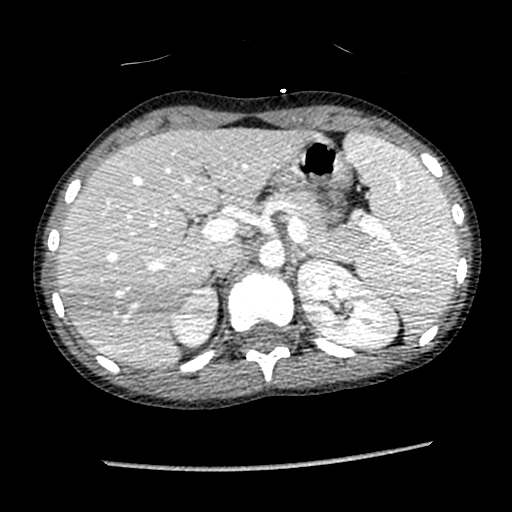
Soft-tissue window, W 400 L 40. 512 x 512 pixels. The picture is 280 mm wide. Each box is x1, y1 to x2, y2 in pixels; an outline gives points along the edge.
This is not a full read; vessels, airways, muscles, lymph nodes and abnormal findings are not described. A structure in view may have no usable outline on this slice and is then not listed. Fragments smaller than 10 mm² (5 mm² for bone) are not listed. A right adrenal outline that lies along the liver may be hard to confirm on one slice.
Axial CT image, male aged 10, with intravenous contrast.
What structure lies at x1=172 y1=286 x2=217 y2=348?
Right kidney.
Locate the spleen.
Outline [350, 131, 382, 138, 406, 150, 438, 182, 450, 206, 458, 246, 453, 294, 442, 316, 413, 343, 405, 342, 404, 325, 397, 310, 365, 284, 355, 271, 357, 259, 376, 241, 379, 231, 370, 210, 367, 188, 342, 150, 343, 137].
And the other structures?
- Spinal canal: x1=247 y1=323 x2=280 y2=351
- Liver: outline [184, 129, 315, 130, 318, 134, 292, 151, 261, 187, 245, 234, 242, 264, 227, 274, 215, 275, 196, 286, 174, 309, 169, 330, 178, 352, 178, 361, 162, 369, 135, 369, 96, 350, 70, 318, 57, 282, 61, 232, 81, 190, 101, 162, 142, 138]
- Stomach: outline [322, 136, 328, 138, 336, 146, 350, 166, 353, 174, 350, 187, 335, 191, 304, 188, 284, 189, 275, 191, 262, 200, 259, 196, 262, 188, 276, 169, 300, 147]
- Pancreas: outline [286, 191, 313, 193, 318, 201, 323, 222, 328, 228, 341, 225, 350, 219, 360, 219, 372, 234, 371, 243, 351, 263, 308, 254, 302, 246, 309, 235, 308, 228, 297, 213, 287, 210, 273, 197, 275, 193]
- Small intestine: x1=317 y1=192 x2=348 y2=227
- Left kidney: outline [312, 257, 343, 267, 394, 311, 398, 330, 390, 343, 374, 350, 353, 349, 330, 340, 310, 322, 298, 295, 297, 271, 303, 261]
- Skeleton: x1=48 y1=229 x2=59 y2=251; x1=53 y1=293 x2=63 y2=317; x1=65 y1=180 x2=80 y2=202; x1=97 y1=356 x2=118 y2=371; x1=181 y1=353 x2=211 y2=371; outline [248, 274, 275, 276, 285, 284, 292, 296, 292, 314, 287, 323, 278, 325, 269, 319, 261, 318, 248, 328, 240, 331, 232, 325, 231, 319, 234, 312, 229, 298, 235, 285]; outline [278, 346, 286, 347, 289, 351, 289, 355, 287, 357, 280, 357, 274, 363, 270, 378, 267, 380, 259, 363, 255, 360, 247, 360, 246, 354, 250, 350, 255, 350, 261, 354, 267, 355]; outline [317, 340, 326, 340, 331, 342, 350, 350, 352, 354, 345, 357, 329, 354, 319, 346]; x1=420 y1=326 x2=437 y2=345; x1=421 y1=153 x2=442 y2=176; x1=452 y1=204 x2=463 y2=223; x1=458 y1=258 x2=466 y2=282
- Outer skin contour: outline [182, 90, 235, 97, 305, 90, 338, 92, 387, 110, 436, 146, 453, 166, 469, 195, 481, 242, 475, 295, 452, 341, 427, 363, 379, 383, 319, 395, 267, 397, 218, 409, 164, 409, 134, 403, 100, 389, 77, 372, 52, 341, 36, 301, 33, 257, 40, 217, 60, 177, 106, 127, 150, 98]